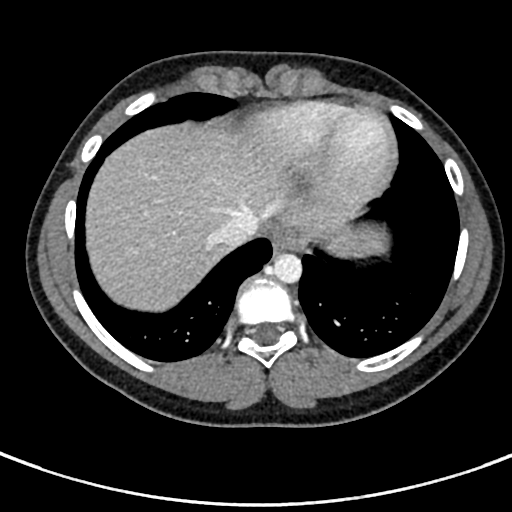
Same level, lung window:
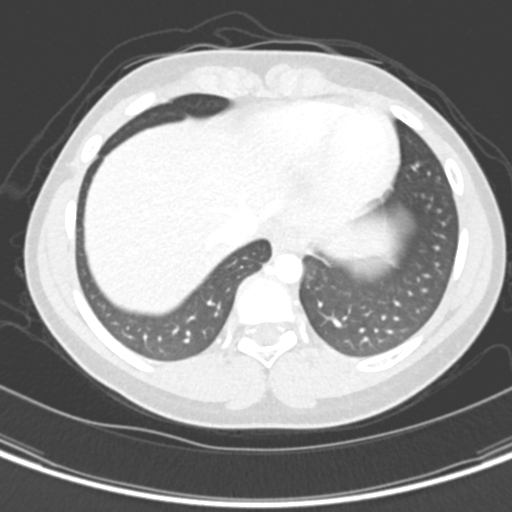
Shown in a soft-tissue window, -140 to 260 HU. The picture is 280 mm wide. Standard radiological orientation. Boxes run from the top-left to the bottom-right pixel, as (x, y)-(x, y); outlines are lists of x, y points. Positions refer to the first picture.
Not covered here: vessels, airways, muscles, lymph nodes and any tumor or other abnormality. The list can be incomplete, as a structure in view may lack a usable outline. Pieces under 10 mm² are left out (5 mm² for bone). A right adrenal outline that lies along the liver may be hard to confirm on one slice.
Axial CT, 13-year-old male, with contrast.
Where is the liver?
Outline (182, 122) (214, 123) (234, 130) (285, 174) (301, 201) (314, 214) (337, 224) (381, 222) (390, 233) (389, 250) (377, 256) (340, 258) (295, 228) (268, 218) (261, 222) (252, 237) (226, 253) (171, 308) (150, 312) (118, 304) (101, 288) (90, 263) (85, 233) (90, 189) (104, 160) (120, 145) (147, 130); 91.8 cm².
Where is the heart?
Outline (322, 98) (349, 99) (382, 111) (388, 117) (397, 145) (397, 163) (383, 193) (367, 201) (357, 214) (342, 221) (316, 212) (286, 171) (245, 136) (238, 126) (241, 115) (257, 104); 39.7 cm².
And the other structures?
Right lung: outline (185, 94) (214, 94) (231, 101) (232, 105) (203, 119) (186, 117) (137, 132) (114, 147) (91, 178) (83, 212) (83, 249) (97, 287) (114, 306) (126, 312) (161, 316) (177, 308) (235, 250) (262, 238) (269, 243) (271, 255) (237, 286) (231, 310) (221, 330) (202, 351) (182, 359) (164, 361) (127, 347) (92, 310) (76, 270) (76, 210) (84, 175) (102, 145) (141, 112); 35.8 cm²
Spinal canal: outline (268, 322) (276, 326) (279, 335) (274, 343) (262, 344) (257, 341) (254, 331) (259, 324)
Esophagus: outline (280, 228) (288, 228) (298, 233) (300, 238) (300, 246) (297, 251) (293, 253) (284, 253) (276, 250) (273, 244) (273, 235); 1.8 cm²
Left lung: outline (394, 118) (414, 130) (443, 167) (457, 209) (457, 248) (443, 296) (423, 325) (386, 351) (357, 357) (336, 350) (312, 328) (298, 296) (304, 273) (302, 261) (305, 256) (317, 257) (320, 252) (355, 272) (366, 274) (394, 262) (396, 227) (374, 211) (392, 188) (400, 163) (398, 137) (392, 122); 55.4 cm²
Bones: (65, 201)-(75, 236); outline (75, 292) (78, 292) (81, 295) (101, 326) (119, 344) (148, 365) (151, 368) (149, 371) (140, 369) (120, 357) (94, 333) (76, 305) (74, 299); (82, 136)-(101, 160); (126, 94)-(153, 114); outline (286, 332) (291, 332) (295, 336) (295, 342) (292, 346) (277, 356) (269, 366) (266, 366) (259, 359) (242, 351) (238, 347) (239, 343) (244, 338) (250, 339) (261, 347) (272, 346) (277, 343) (280, 337); outline (258, 280) (272, 282) (286, 293) (292, 314) (290, 319) (280, 321) (260, 321) (256, 323) (246, 323) (242, 321) (239, 310) (239, 301) (242, 295) (254, 286); outline (415, 338) (419, 339) (419, 343) (417, 346) (393, 365) (378, 371) (363, 371) (358, 367) (358, 365) (364, 360) (384, 354); (392, 106)-(421, 128); outline (449, 160) (452, 160) (457, 165) (461, 174) (463, 189) (460, 193) (454, 190) (446, 173) (445, 165) (446, 162); outline (463, 231) (467, 233) (467, 248) (465, 253) (465, 260) (460, 273) (457, 276) (455, 276) (454, 268) (456, 263) (456, 256) (460, 236)
Skin surface: outline (208, 50) (315, 52) (351, 58) (378, 68) (396, 78) (430, 106) (453, 129) (479, 167) (495, 201) (503, 230) (505, 264) (499, 291) (483, 326) (467, 348) (442, 373) (406, 399) (378, 413) (324, 427) (210, 427) (187, 423) (147, 409) (97, 379) (64, 348) (42, 318) (28, 285) (26, 236) (44, 183) (70, 137) (100, 99) (131, 72) (168, 56)